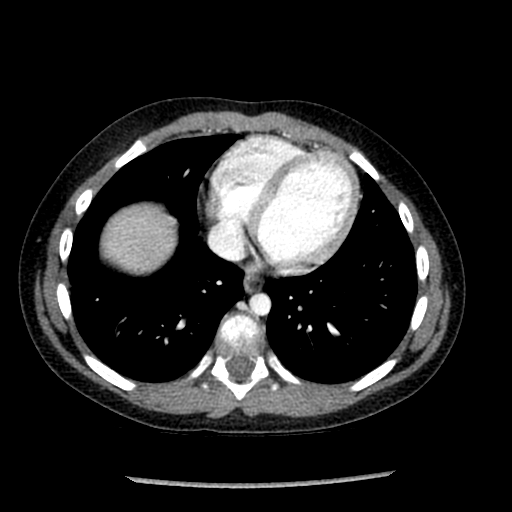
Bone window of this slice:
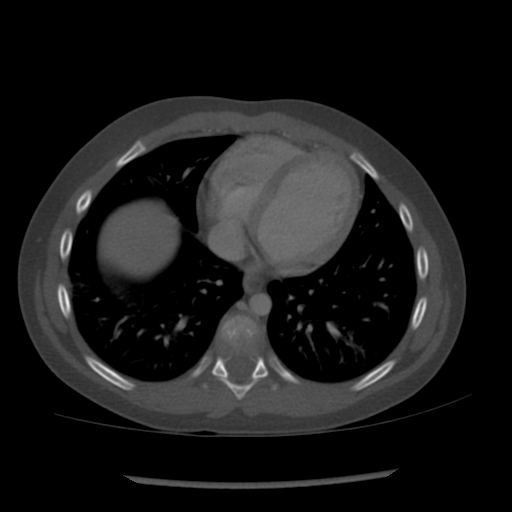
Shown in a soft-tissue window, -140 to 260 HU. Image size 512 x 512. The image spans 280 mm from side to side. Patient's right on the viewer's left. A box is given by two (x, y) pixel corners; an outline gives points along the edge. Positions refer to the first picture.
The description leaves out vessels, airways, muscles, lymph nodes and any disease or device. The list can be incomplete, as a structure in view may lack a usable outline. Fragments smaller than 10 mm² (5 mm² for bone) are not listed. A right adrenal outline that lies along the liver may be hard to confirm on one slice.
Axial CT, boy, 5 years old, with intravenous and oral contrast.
Structures:
Right lung: outline (226, 134) (235, 135) (235, 140) (212, 161) (197, 186) (195, 236) (218, 258) (242, 272) (243, 294) (221, 316) (209, 345) (195, 364) (165, 381) (136, 379) (100, 358) (78, 329) (68, 274) (76, 229) (98, 193) (129, 162) (168, 142) with a hole (141, 198) (162, 199) (178, 217) (182, 224) (178, 251) (163, 270) (148, 280) (108, 278) (99, 271) (95, 257) (101, 224) (118, 206) with a hole (180, 313) (188, 320) (183, 330) (175, 332) (173, 328) with a hole (125, 315) (127, 319) (118, 327) (121, 333) (115, 338) (113, 329). The liver is at outline (141, 202) (156, 202) (169, 212) (177, 223) (177, 243) (173, 254) (164, 265) (147, 275) (133, 276) (121, 271) (107, 260) (100, 251) (99, 241) (107, 220) (114, 212). Heart at outline (256, 133) (297, 138) (328, 148) (348, 160) (357, 177) (359, 202) (347, 234) (323, 264) (307, 273) (282, 276) (247, 267) (230, 255) (210, 224) (206, 191) (216, 162) (238, 140). The spinal canal is at (227, 357)-(254, 378). Esophagus at (243, 275)-(262, 293). Left lung: outline (367, 176) (397, 213) (413, 250) (415, 297) (407, 326) (385, 358) (364, 373) (343, 381) (307, 379) (290, 369) (270, 343) (267, 324) (272, 298) (266, 287) (272, 280) (306, 276) (334, 256) (348, 237) (360, 211) with a hole (327, 321) (333, 321) (342, 332) (337, 340) (325, 328) with a hole (308, 323) (314, 327) (311, 334) (313, 350) (305, 335) with a hole (349, 334) (363, 353) (345, 344) (343, 339) (347, 339). The bones are at (57, 284)-(70, 317); (59, 230)-(72, 259); (75, 190)-(91, 213); outline (87, 356) (97, 360) (124, 379) (132, 383) (133, 387) (131, 389) (123, 389) (103, 378) (94, 371) (88, 364) (86, 360); (116, 140)-(145, 166); (193, 356)-(209, 376); outline (219, 357) (224, 360) (224, 365) (228, 373) (227, 379) (232, 383) (238, 385) (250, 383) (253, 380) (251, 374) (258, 358) (260, 357) (263, 360) (267, 370) (267, 375) (260, 378) (240, 399) (238, 399) (234, 393) (212, 373) (212, 369); (221, 316)-(255, 339); (270, 357)-(296, 382); (350, 152)-(378, 178); outline (391, 360) (394, 362) (392, 367) (382, 377) (361, 389) (355, 390) (352, 388) (370, 372); (399, 203)-(413, 231); (412, 297)-(426, 328); (416, 247)-(428, 279). The skin surface is at outline (190, 96) (246, 101) (303, 100) (321, 104) (369, 127) (417, 170) (441, 207) (457, 242) (463, 265) (465, 300) (459, 330) (449, 353) (435, 374) (416, 392) (375, 415) (321, 432) (265, 436) (231, 436) (206, 431) (171, 433) (131, 421) (102, 407) (65, 383) (46, 364) (29, 335) (18, 290) (22, 244) (38, 205) (72, 157) (109, 124) (152, 102).